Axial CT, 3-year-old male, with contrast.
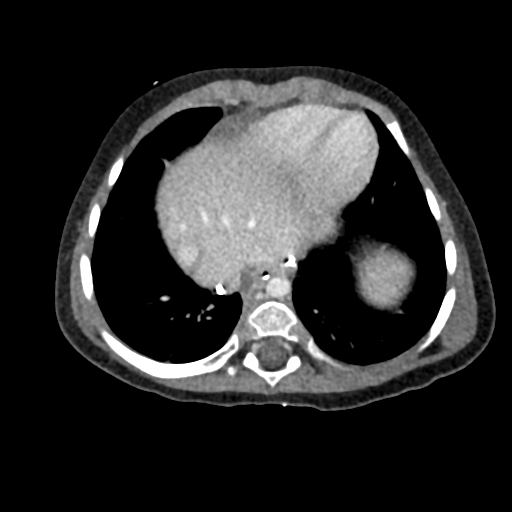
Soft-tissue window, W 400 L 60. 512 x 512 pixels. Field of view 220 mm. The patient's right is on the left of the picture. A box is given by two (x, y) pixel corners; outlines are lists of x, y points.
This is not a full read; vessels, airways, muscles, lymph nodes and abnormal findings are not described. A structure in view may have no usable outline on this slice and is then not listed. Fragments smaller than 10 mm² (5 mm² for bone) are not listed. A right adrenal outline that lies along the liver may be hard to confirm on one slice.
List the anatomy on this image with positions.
Right lung: outline (197, 108) (216, 108) (219, 116) (196, 141) (187, 143) (171, 157) (159, 157) (162, 166) (151, 193) (154, 226) (173, 264) (200, 291) (208, 294) (206, 305) (195, 317) (197, 322) (213, 318) (210, 312) (217, 306) (215, 300) (219, 297) (226, 299) (237, 295) (241, 306) (226, 339) (211, 353) (191, 361) (157, 359) (127, 343) (108, 323) (94, 287) (92, 257) (100, 218) (137, 146) (172, 116)
Liver: outline (226, 137) (251, 142) (283, 164) (297, 178) (312, 202) (336, 226) (331, 235) (299, 255) (287, 254) (274, 266) (246, 269) (237, 288) (227, 284) (205, 286) (192, 279) (172, 255) (157, 214) (158, 192) (170, 165) (192, 148); outline (379, 249) (387, 249) (393, 251) (402, 256) (404, 259) (373, 269) (360, 277) (358, 273) (358, 266) (362, 258) (367, 254)
Heart: outline (299, 104) (321, 104) (360, 111) (368, 118) (375, 134) (376, 156) (367, 182) (349, 203) (333, 213) (328, 213) (314, 202) (291, 169) (245, 136) (246, 130) (257, 119)
Esophagus: (252, 267)-(281, 286)
Spinal canal: (258, 338)-(287, 368)
Left lung: outline (367, 112) (374, 113) (383, 121) (415, 169) (441, 233) (447, 284) (435, 319) (412, 348) (386, 362) (360, 366) (335, 359) (315, 343) (293, 308) (291, 284) (306, 250) (336, 230) (343, 214) (369, 179) (377, 143) with a hole (380, 249) (400, 257) (410, 270) (401, 295) (387, 305) (374, 303) (364, 295) (359, 276) (360, 264) (366, 256)
Spleen: (360, 262)-(413, 307)
Skeleton: (80, 255)-(92, 298); (89, 204)-(99, 235); outline (103, 332) (106, 332) (129, 350) (156, 362) (166, 364) (186, 364) (206, 358) (220, 350) (234, 334) (237, 336) (237, 348) (217, 369) (190, 376) (164, 378) (143, 371) (119, 355) (106, 341); (108, 159)-(122, 185); outline (250, 352) (256, 358) (258, 362) (258, 367) (264, 372) (277, 372) (283, 370) (287, 366) (289, 359) (293, 356) (296, 356) (299, 359) (300, 363) (293, 371) (282, 376) (272, 385) (262, 376) (244, 364) (244, 360) (247, 354); (248, 301)-(297, 340); (308, 340)-(323, 358); (387, 121)-(407, 152); outline (451, 289) (454, 290) (455, 298) (449, 315) (442, 328) (435, 337) (425, 346) (422, 347) (429, 338) (431, 328) (438, 315) (443, 300) (446, 294); (426, 189)-(440, 219); (445, 241)-(456, 273)
Outer skin contour: outline (292, 65) (335, 67) (366, 76) (396, 94) (421, 122) (457, 186) (479, 235) (495, 308) (493, 329) (486, 345) (466, 366) (439, 380) (399, 395) (340, 410) (287, 405) (222, 406) (179, 401) (130, 385) (102, 370) (73, 347) (60, 327) (55, 308) (55, 275) (60, 239) (70, 206) (105, 135) (132, 102) (153, 86) (171, 78) (213, 68)